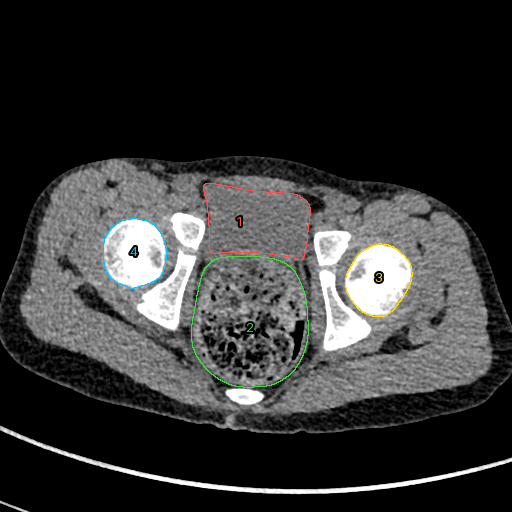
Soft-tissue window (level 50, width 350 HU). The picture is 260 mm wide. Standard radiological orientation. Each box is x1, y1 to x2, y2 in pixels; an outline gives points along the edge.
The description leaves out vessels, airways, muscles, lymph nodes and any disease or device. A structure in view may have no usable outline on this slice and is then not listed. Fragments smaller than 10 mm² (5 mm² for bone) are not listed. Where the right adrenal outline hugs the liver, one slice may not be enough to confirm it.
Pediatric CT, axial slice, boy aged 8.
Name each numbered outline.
1: urinary bladder
2: rectum
3: left femoral head
4: right femoral head
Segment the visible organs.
- Urinary bladder: outline [205, 183, 253, 191, 293, 193, 305, 199, 310, 215, 303, 258, 257, 252, 212, 253, 203, 190]
- Rectum: outline [226, 256, 260, 256, 280, 260, 295, 271, 303, 288, 308, 320, 305, 350, 295, 369, 274, 384, 253, 387, 228, 384, 203, 366, 192, 347, 191, 324, 202, 272, 212, 260]
- Right femoral head: outline [130, 218, 147, 220, 154, 224, 163, 236, 166, 247, 165, 267, 161, 276, 150, 283, 134, 288, 129, 288, 111, 279, 103, 262, 103, 242, 107, 232, 119, 221]
- Left femoral head: outline [378, 243, 393, 246, 403, 254, 410, 263, 412, 276, 406, 292, 395, 308, 386, 315, 372, 316, 359, 310, 350, 299, 345, 287, 345, 277, 355, 257, 364, 249]
- Other bones: outline [180, 250, 186, 255, 194, 256, 195, 260, 183, 291, 178, 322, 172, 329, 150, 319, 140, 312, 137, 306, 144, 301, 142, 296, 145, 293, 164, 282, 172, 274]; x1=171 y1=213 x2=204 y2=249; x1=226 y1=389 x2=262 y2=403; x1=314 y1=230 x2=350 y2=265; outline [322, 270, 327, 270, 335, 276, 335, 290, 340, 300, 365, 320, 370, 327, 365, 337, 344, 347, 335, 349, 326, 349, 324, 347, 327, 322, 324, 296, 320, 282, 320, 272]
- Outer skin contour: outline [221, 156, 281, 158, 347, 178, 397, 184, 432, 196, 453, 209, 481, 242, 499, 293, 510, 310, 510, 381, 475, 407, 416, 423, 336, 433, 270, 434, 187, 423, 98, 401, 35, 375, 1, 349, 1, 284, 14, 263, 30, 211, 53, 179, 81, 164, 109, 158, 182, 161]